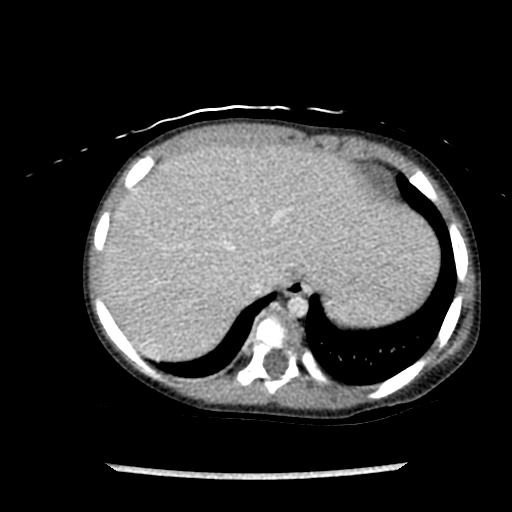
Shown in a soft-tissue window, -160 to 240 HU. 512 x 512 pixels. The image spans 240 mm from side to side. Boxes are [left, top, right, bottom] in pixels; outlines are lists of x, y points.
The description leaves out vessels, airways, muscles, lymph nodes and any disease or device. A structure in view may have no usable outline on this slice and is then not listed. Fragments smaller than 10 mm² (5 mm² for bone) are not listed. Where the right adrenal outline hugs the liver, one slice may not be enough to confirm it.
Axial CT image, boy aged 2, IV contrast given.
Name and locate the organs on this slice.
| Label | Position |
|---|---|
| Spinal canal | outline 273,350 283,352 287,358 287,367 281,373 271,373 263,365 264,356 269,351 |
| Right lung | outline 267,296 271,296 271,299 254,315 243,342 231,359 222,367 205,375 179,375 168,370 164,366 167,364 192,362 213,352 222,343 237,318 249,306 |
| Left lung | outline 398,175 403,175 439,213 451,244 455,285 435,336 413,362 379,381 349,383 329,372 310,347 306,332 310,299 316,297 326,320 341,333 382,330 410,318 424,306 442,269 440,239 427,218 402,194 |
| Heart | outline 367,163 380,165 389,172 395,184 395,194 392,197 376,194 367,187 361,175 361,169 |
| Esophagus | [282, 280, 307, 295] |
| Liver | outline 232,143 288,145 331,154 349,164 373,196 419,215 431,228 439,249 439,266 429,293 424,290 424,266 419,249 410,241 398,239 382,246 355,277 333,291 317,291 306,277 300,275 285,278 245,306 218,343 201,355 163,360 139,350 116,322 103,287 104,249 114,216 128,193 165,161 191,150 |
| Spleen | outline 397,244 412,248 421,261 421,290 412,308 392,321 370,327 351,327 333,320 325,308 326,298 333,292 356,285 377,256 |
| Bones | [94, 213, 109, 249]; outline 99,301 104,305 109,312 115,324 130,344 136,355 153,373 152,375 149,372 147,372 142,366 131,359 118,347 108,335 97,312 97,303; outline 148,156 153,162 151,167 142,178 131,186 131,188 128,187 125,183 125,179 129,171 140,160; outline 268,318 283,330 281,333 282,337 280,339 280,343 278,346 271,347 264,354 262,366 265,370 267,377 256,377 248,384 243,385 237,378 238,374 252,360 254,356 254,347 258,343 256,341 257,328 264,320; outline 292,358 295,359 294,361 297,368 297,375 291,377 271,393 265,385 265,383 267,381 281,380; [303, 352, 323, 379]; outline 418,362 423,362 423,364 419,371 408,382 384,396 372,397 371,395 374,394 387,380; [410, 171, 435, 198]; outline 459,297 461,299 459,315 449,337 446,342 442,345 440,341 440,330 442,324 450,306; outline 453,225 455,225 457,231 462,238 467,253 467,267 463,279 460,278 458,275 456,262 454,258 454,251 450,234 450,230 |
| Skin surface | outline 236,115 276,117 382,134 420,152 448,181 465,211 477,247 480,326 467,358 428,393 407,403 340,419 206,411 184,405 146,385 125,370 104,347 88,316 82,285 86,238 104,192 126,160 156,135 194,120 |